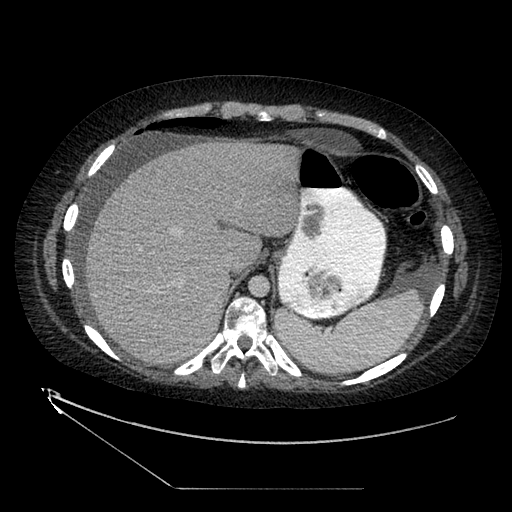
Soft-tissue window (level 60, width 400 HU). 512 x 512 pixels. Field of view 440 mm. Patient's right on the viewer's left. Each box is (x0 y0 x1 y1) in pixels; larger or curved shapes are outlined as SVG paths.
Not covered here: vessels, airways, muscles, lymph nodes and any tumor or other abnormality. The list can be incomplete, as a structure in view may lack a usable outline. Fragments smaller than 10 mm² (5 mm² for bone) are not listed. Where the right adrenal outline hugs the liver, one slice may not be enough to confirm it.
Transverse CT slice, 16 y, boy, IV and oral contrast given.
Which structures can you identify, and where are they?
Spinal canal at (237 335 251 350). The right lung is at (169 118 218 127). The liver is at outline M210 141L285 143L298 147L300 160L295 223L284 236L262 235L254 260L247 267L228 275V288L215 332L196 354L176 365H150L116 345L94 311L86 283L88 239L108 197L136 168L167 152Z. Spleen: outline M410 289L419 290L424 297L412 332L393 354L363 369L339 373L310 369L286 350L275 332L274 313L280 307L306 318L327 333L358 308Z. Stomach at outline M310 149L320 150L329 157L348 189L383 223L386 234L382 266L373 293L357 305L327 317H313L284 304L277 288L279 257L294 235L300 218L301 166L304 153Z. The large intestine is at outline M366 154L387 155L406 163L411 168L419 182L427 213L422 225L410 226L400 215L377 208L357 191L350 180L348 164L352 158Z. Bones: (62 259 74 287); (63 204 78 230); outline M86 325L90 326L98 332L110 349L118 357V359L106 353L89 337L84 327Z; outline M112 144L114 146V149L107 159L94 173L88 175L89 169L96 158L102 151Z; outline M237 298L251 299L262 308L265 314L264 329L296 365L301 374L299 376L291 375L280 366L272 375L255 355L246 356L243 359L233 355L216 374L212 371L211 360L227 343L225 340L203 357L201 366L195 371L187 375L175 373L177 368L197 355L218 333L224 330L226 311Z with a hole M244 334L253 340L249 349L238 347V340Z; (238 374 245 387); (259 111 270 120); outline M401 353L405 354V357L400 363L389 371L365 382L352 384L342 383L346 380L355 379L359 377L369 369Z; (374 129 385 138); outline M417 165L423 167L431 176L437 188L436 193L431 192L422 181L416 171Z; outline M440 284H442L444 287V294L435 313L431 315L429 307L430 302L434 292Z; (440 225 454 254). The skin surface is at outline M218 74L303 78L371 94L416 113L436 128L457 151L481 186L493 211L501 240V280L485 341L475 356L454 375L422 391L367 405L311 411L287 407L234 409L122 389L65 365L45 349L24 313L14 270L18 217L41 169L64 137L84 117L113 98L152 84Z.